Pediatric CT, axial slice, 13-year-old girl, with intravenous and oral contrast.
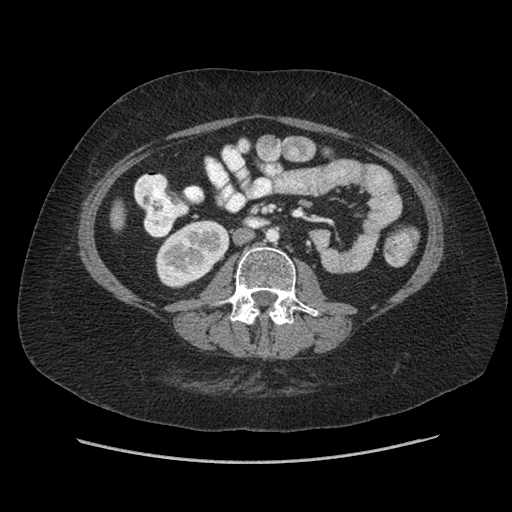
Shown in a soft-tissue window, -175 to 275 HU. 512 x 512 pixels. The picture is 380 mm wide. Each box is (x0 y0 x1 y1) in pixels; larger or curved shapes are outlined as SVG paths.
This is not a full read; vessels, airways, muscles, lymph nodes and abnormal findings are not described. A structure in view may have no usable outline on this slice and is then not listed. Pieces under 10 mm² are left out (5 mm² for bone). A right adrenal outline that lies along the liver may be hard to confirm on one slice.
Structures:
| Organ or tissue | Where |
|---|---|
| Liver | (109 195 126 232); area 3.0 cm² |
| Duodenum | (244 217 269 228); area 1.3 cm² |
| Small bowel | outline M227 142L233 144L250 171L277 162L286 171L318 167L333 157L377 164L392 175L401 198V212L378 233L372 258L366 267L348 273L328 271L309 233L315 229H326L330 232L329 246L337 251L347 250L360 234L362 222L368 214V196L351 185H343L320 195L272 193L248 200L236 212L223 210L212 190L204 162L209 156L221 163V149Z; area 51.8 cm² |
| Large bowel | outline M154 170L163 173L168 178L171 189L199 185L204 193L203 202L192 205L185 215L176 218L169 232L164 236H154L145 230L144 220L146 213L134 197V186L138 177L147 171Z; (236 137 251 152); (256 134 315 162); (384 223 420 268); area 31.0 cm² |
| Right kidney | outline M206 220L214 221L225 229L228 240L225 253L197 279L182 286L165 284L161 280L157 268V255L161 246L171 235L185 226Z; area 18.5 cm² |
| Bone | outline M252 248H272L283 253L291 261L296 270L294 296L299 303L317 311L315 315L313 311L307 312L296 308L292 312L290 323L286 321L278 324L269 314L276 309L274 304L278 295L268 289H259L250 294L253 300L252 307L258 312L253 320L247 323L231 319L233 305L216 302L229 299L235 293L239 264L242 257Z |
| Body surface (skin) | outline M202 68L325 70L345 74L387 91L426 125L455 161L479 202L507 289V302L497 338L485 367L477 377L432 401L359 425L296 433H260L197 431L126 417L79 398L31 363L18 330L20 281L40 210L60 169L96 119L121 96L156 78Z |